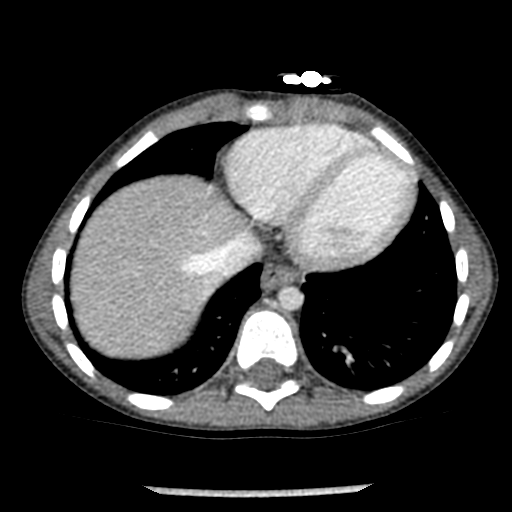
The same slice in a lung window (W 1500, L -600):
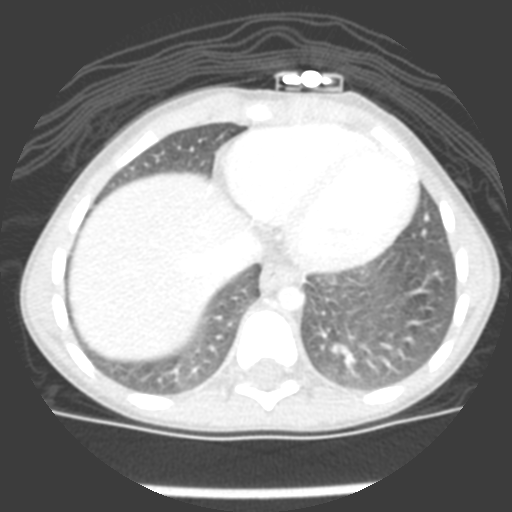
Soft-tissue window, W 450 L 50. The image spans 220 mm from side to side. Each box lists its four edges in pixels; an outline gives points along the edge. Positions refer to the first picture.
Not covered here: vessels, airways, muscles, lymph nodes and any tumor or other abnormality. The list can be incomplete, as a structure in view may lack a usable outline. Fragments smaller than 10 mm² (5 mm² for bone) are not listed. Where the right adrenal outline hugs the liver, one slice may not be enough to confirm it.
Pediatric CT, axial slice, male aged 5, with intravenous and oral contrast.
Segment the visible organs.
The liver is at outline (163, 177) (197, 178) (217, 186) (261, 234) (263, 252) (258, 259) (226, 277) (211, 291) (189, 333) (175, 347) (148, 356) (112, 355) (89, 341) (76, 318) (72, 281) (78, 245) (88, 222) (108, 199) (135, 184). The right lung is at outline (255, 263) (262, 269) (261, 296) (244, 317) (224, 364) (198, 387) (171, 396) (131, 391) (106, 378) (87, 356) (83, 342) (118, 357) (144, 357) (169, 350) (187, 336) (213, 292) (228, 278); outline (220, 120) (238, 121) (245, 124) (247, 129) (222, 151) (208, 180) (187, 176) (153, 178) (125, 187) (101, 203) (95, 203) (102, 187) (117, 170) (168, 132) (197, 123). Heart: outline (306, 123) (331, 124) (356, 132) (415, 175) (413, 206) (402, 226) (381, 250) (350, 267) (331, 270) (301, 267) (287, 248) (282, 228) (249, 214) (234, 200) (224, 183) (224, 158) (241, 135) (250, 130). Spinal canal at outline (264, 361) (275, 362) (279, 364) (281, 367) (281, 376) (279, 380) (273, 386) (268, 388) (258, 385) (252, 379) (252, 371) (254, 367) (257, 364). Esophagus at outline (266, 265) (283, 265) (288, 267) (291, 270) (291, 276) (289, 280) (273, 291) (264, 290) (261, 287) (260, 278) (262, 270). The left lung is at outline (421, 186) (437, 205) (454, 260) (456, 300) (447, 333) (424, 364) (398, 381) (371, 389) (336, 383) (314, 368) (302, 344) (300, 319) (306, 279) (311, 274) (335, 276) (363, 270) (408, 223). Bones: left=52, top=248, right=65, bottom=283; left=52, top=295, right=67, bottom=328; left=67, top=344, right=93, bottom=376; left=69, top=196, right=89, bottom=232; outline (149, 131) (157, 139) (130, 160) (118, 166) (117, 161); left=128, top=394, right=172, bottom=410; outline (289, 380) (293, 381) (296, 384) (298, 387) (297, 390) (279, 399) (269, 410) (265, 409) (254, 398) (238, 393) (235, 390) (236, 386) (246, 384) (249, 387) (253, 387) (260, 391) (272, 392) (279, 389) (283, 383); outline (261, 311) (277, 314) (289, 326) (296, 350) (295, 360) (290, 365) (287, 366) (267, 356) (261, 357) (246, 368) (239, 364) (237, 353) (244, 325) (254, 313); left=247, top=105, right=269, bottom=120; left=364, top=386, right=402, bottom=404; outline (377, 127) (382, 129) (400, 144) (407, 151) (413, 162) (410, 164) (399, 158) (373, 135) (372, 130); left=429, top=341, right=452, bottom=371; left=440, top=201, right=454, bottom=231; left=454, top=294, right=469, bottom=325; left=456, top=249, right=468, bottom=281. Skin surface: outline (224, 88) (275, 89) (306, 98) (347, 91) (369, 101) (402, 124) (420, 142) (483, 229) (497, 265) (497, 288) (485, 322) (453, 371) (399, 411) (365, 423) (321, 431) (209, 432) (157, 425) (124, 415) (89, 395) (51, 362) (32, 336) (22, 307) (24, 275) (40, 237) (80, 176) (111, 142) (149, 112) (189, 94).